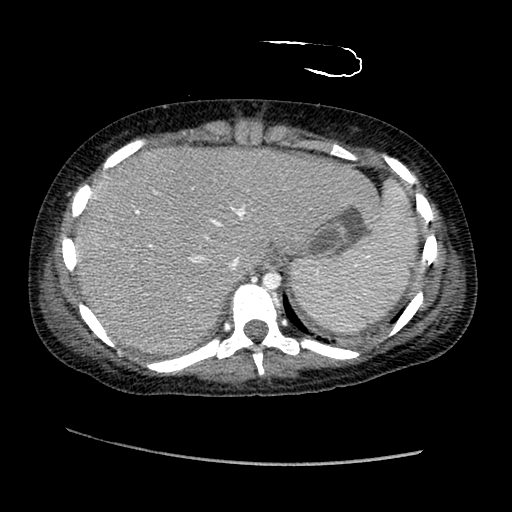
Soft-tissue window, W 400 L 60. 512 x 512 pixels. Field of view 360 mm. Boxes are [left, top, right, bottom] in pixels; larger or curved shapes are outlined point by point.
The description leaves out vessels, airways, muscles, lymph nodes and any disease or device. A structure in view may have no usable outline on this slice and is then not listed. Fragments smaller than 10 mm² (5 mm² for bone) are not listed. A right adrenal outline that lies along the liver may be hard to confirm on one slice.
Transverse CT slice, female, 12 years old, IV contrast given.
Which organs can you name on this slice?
Liver, right breast, vertebral canal, spleen, stomach and left breast.
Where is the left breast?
Outline 335,108 356,112 397,128 405,136 404,151 402,153 392,153 343,141 331,136 324,129 321,120 328,111.
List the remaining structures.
Liver: outline 182,146 275,147 337,159 369,179 378,195 380,216 372,229 353,206 331,217 287,254 239,283 231,293 221,326 211,337 183,351 158,355 122,343 90,305 80,282 77,238 96,188 111,171 142,152
Right breast: outline 157,105 162,106 166,111 168,119 166,127 140,133 124,141 101,159 93,158 86,151 85,143 95,133 126,116
Vertebral canal: outline 253,319 263,321 267,327 265,335 259,340 253,340 249,338 244,331 244,326 250,320
Spleen: outline 388,178 395,180 401,188 415,220 417,249 411,275 394,305 373,324 354,332 332,331 315,322 299,306 291,287 291,263 298,259 335,258 366,238 381,219 382,186
Stomach: outline 329,225 337,225 341,227 343,230 343,237 341,241 334,248 326,253 316,256 308,255 306,253 306,249 311,238 321,229
Bone: outline 65,238 70,239 76,248 76,262 71,269 69,269 66,266 63,260 62,243; outline 85,185 91,190 92,193 84,208 80,213 75,216 72,212 72,203 77,192; outline 81,305 87,307 92,312 106,331 105,333 113,343 113,345 107,344 94,333 80,313 79,307; outline 138,140 142,141 143,143 137,150 115,165 105,168 104,167 107,159 115,152 128,144; outline 252,283 265,288 272,298 276,312 275,322 280,333 285,338 291,338 298,343 299,351 295,355 286,353 278,347 266,345 264,338 269,332 269,326 263,320 254,318 243,326 243,332 251,343 248,346 240,347 229,356 219,358 216,352 214,355 172,372 160,372 148,366 152,363 181,357 212,341 217,341 219,345 229,338 235,328 234,295 241,286; [253, 353, 264, 374]; outline 306,340 312,340 331,347 347,349 356,352 357,355 355,357 347,359 331,358 322,355 308,347 303,347 301,343; [331, 144, 355, 159]; outline 385,157 392,158 403,165 415,178 413,182 410,183 406,181 394,171 386,161; outline 420,292 422,295 422,302 415,313 403,326 391,335 390,333 400,316 409,303; outline 416,194 422,195 427,200 431,208 433,217 427,222 417,209; outline 431,235 435,238 436,241 437,254 434,261 429,264 426,259 423,263 422,255 424,245 427,238
Body surface (skin): outline 228,98 306,102 359,112 406,133 439,163 463,209 477,271 473,314 462,335 449,349 423,363 326,391 297,395 205,397 138,395 119,391 69,367 46,348 30,312 28,260 40,206 64,163 93,134 134,112 173,102